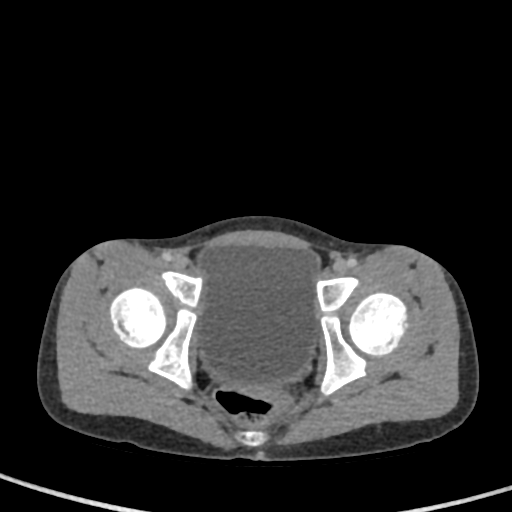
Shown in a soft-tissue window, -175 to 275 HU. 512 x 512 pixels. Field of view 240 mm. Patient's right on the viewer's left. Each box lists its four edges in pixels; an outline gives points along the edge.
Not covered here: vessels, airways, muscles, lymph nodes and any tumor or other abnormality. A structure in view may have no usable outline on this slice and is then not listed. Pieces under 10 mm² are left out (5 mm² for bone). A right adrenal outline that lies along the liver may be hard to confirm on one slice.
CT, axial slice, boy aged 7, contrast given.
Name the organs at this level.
Urinary bladder, rectum, right femoral head and left femoral head.
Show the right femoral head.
Outline (132, 288) (142, 289) (153, 294) (161, 305) (165, 319) (164, 329) (160, 337) (153, 343) (142, 347) (135, 347) (122, 341) (112, 325) (110, 316) (110, 306) (113, 300) (124, 290).
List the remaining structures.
- Urinary bladder: outline (220, 243) (298, 246) (319, 256) (315, 283) (318, 303) (315, 346) (305, 367) (286, 381) (266, 387) (232, 385) (214, 376) (202, 360) (197, 329) (204, 283) (198, 258) (207, 246)
- Rectum: left=212, top=386, right=291, bottom=428
- Left femoral head: outline (378, 293) (390, 294) (403, 303) (406, 309) (407, 326) (399, 342) (390, 352) (382, 355) (372, 355) (360, 349) (353, 342) (349, 331) (349, 321) (353, 311) (363, 299)
- Other bones: outline (181, 309) (186, 309) (195, 315) (195, 321) (188, 344) (187, 364) (190, 374) (190, 383) (187, 388) (151, 371) (148, 367) (155, 359) (155, 354) (158, 349) (174, 330) (177, 314); left=162, top=272, right=201, bottom=306; left=235, top=431, right=267, bottom=445; left=317, top=277, right=358, bottom=311; outline (324, 316) (334, 316) (339, 320) (340, 333) (343, 340) (365, 361) (364, 375) (345, 383) (328, 394) (322, 391) (322, 383) (327, 365) (326, 343) (321, 322)
- Skin surface: outline (243, 216) (286, 218) (347, 240) (406, 246) (439, 263) (452, 276) (463, 295) (476, 344) (477, 395) (465, 419) (448, 433) (418, 445) (368, 455) (304, 461) (206, 459) (174, 455) (91, 437) (55, 420) (44, 407) (38, 391) (38, 352) (52, 295) (69, 265) (88, 249) (106, 241) (169, 237)